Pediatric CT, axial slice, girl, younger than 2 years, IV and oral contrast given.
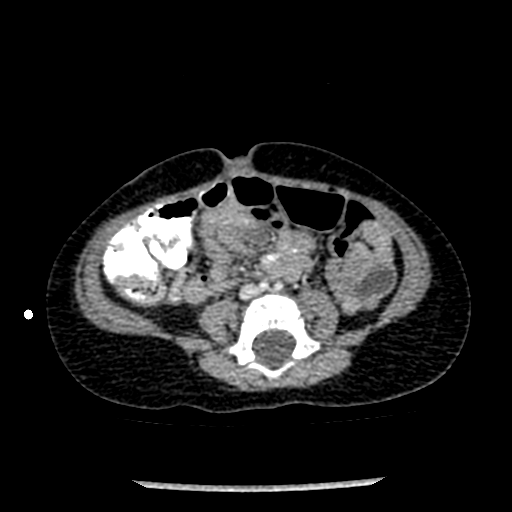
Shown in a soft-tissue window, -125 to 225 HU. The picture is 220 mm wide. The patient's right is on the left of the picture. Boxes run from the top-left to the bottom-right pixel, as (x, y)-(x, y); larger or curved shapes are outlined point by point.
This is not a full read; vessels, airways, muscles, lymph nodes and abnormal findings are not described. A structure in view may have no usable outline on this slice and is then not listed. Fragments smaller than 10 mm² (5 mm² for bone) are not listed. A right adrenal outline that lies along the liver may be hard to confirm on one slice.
Structures:
[{"structure": "large intestine", "location": ["outline (138, 215) (145, 216) (151, 223) (152, 230) (145, 238) (145, 244) (158, 264) (166, 286) (164, 297) (148, 305) (137, 305) (127, 300) (109, 283) (103, 270) (103, 254) (110, 239) (126, 221)", "(326, 262)-(342, 295)"]},
{"structure": "small intestine", "location": ["outline (241, 172) (276, 183) (339, 192) (355, 198) (376, 213) (391, 234) (397, 270) (395, 283) (385, 298) (358, 313) (342, 313) (339, 297) (344, 288) (344, 277) (331, 258) (327, 235) (323, 233) (317, 240) (311, 270) (297, 281) (258, 279) (197, 303) (166, 303) (175, 273) (162, 269) (146, 243) (154, 226) (145, 212) (160, 202) (189, 194)"]},
{"structure": "bones", "location": ["outline (272, 294) (286, 297) (294, 302) (299, 311) (298, 318) (303, 321) (303, 329) (306, 335) (319, 345) (308, 355) (295, 358) (292, 354) (297, 341) (286, 329) (269, 327) (256, 334) (251, 342) (255, 363) (270, 371) (279, 370) (286, 364) (293, 363) (275, 377) (249, 367) (250, 361) (244, 364) (239, 363) (238, 357) (230, 352) (230, 348) (239, 340) (246, 310) (251, 303) (256, 299)"]},
{"structure": "skin surface", "location": ["outline (267, 142) (308, 144) (343, 156) (386, 181) (439, 227) (454, 248) (469, 287) (469, 326) (453, 363) (439, 378) (417, 391) (382, 403) (356, 407) (297, 405) (214, 414) (180, 408) (136, 409) (112, 403) (90, 392) (61, 361) (44, 316) (49, 274) (65, 241) (108, 196) (162, 160) (195, 149) (239, 153)"]}]